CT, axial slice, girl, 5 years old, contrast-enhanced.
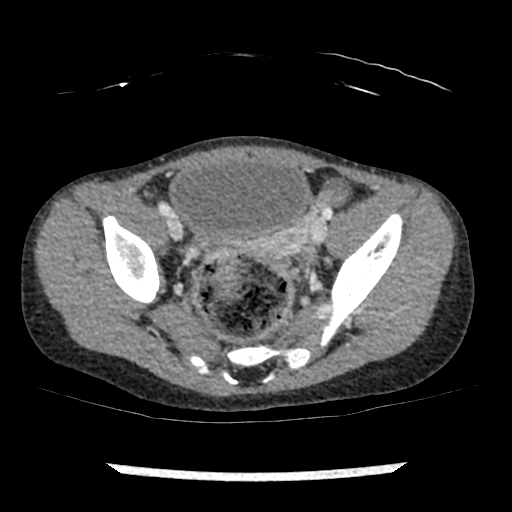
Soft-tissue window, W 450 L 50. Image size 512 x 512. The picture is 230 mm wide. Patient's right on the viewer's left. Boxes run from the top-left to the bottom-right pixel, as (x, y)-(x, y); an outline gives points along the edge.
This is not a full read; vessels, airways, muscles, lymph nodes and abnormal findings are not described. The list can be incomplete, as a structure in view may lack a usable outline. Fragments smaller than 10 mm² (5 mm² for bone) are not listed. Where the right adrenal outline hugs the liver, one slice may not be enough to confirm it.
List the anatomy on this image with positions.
| Label | Position |
|---|---|
| Bladder | outline (226, 157) (273, 159) (299, 171) (308, 188) (308, 200) (301, 218) (283, 229) (241, 241) (198, 239) (172, 202) (171, 181) (185, 168) |
| Rectum | outline (219, 248) (263, 252) (277, 259) (289, 273) (295, 294) (293, 309) (285, 325) (271, 337) (250, 344) (227, 343) (214, 336) (202, 322) (190, 296) (202, 260) |
| Uterus with cervix | outline (311, 210) (314, 211) (316, 215) (308, 226) (307, 240) (305, 244) (295, 253) (290, 255) (282, 255) (234, 245) (239, 242) (260, 238) (289, 228) (298, 223) |
| Bone | outline (108, 216) (113, 216) (120, 226) (139, 237) (152, 251) (157, 266) (159, 285) (154, 298) (149, 302) (134, 299) (114, 279) (105, 247) (103, 219); (191, 356)-(207, 372); (223, 372)-(237, 384); (228, 346)-(279, 365); (286, 348)-(309, 368); outline (392, 214) (397, 214) (401, 219) (400, 240) (395, 255) (368, 294) (322, 345) (322, 335) (324, 328) (330, 322) (332, 310) (321, 309) (330, 307) (333, 303) (331, 291) (343, 263) |
| Body surface (skin) | outline (227, 136) (288, 140) (407, 174) (435, 188) (452, 204) (467, 235) (474, 293) (464, 336) (441, 368) (411, 387) (384, 395) (258, 412) (211, 413) (174, 409) (141, 399) (63, 366) (40, 350) (24, 320) (21, 267) (28, 230) (42, 206) (61, 188) (83, 176) (142, 162) (195, 142) |